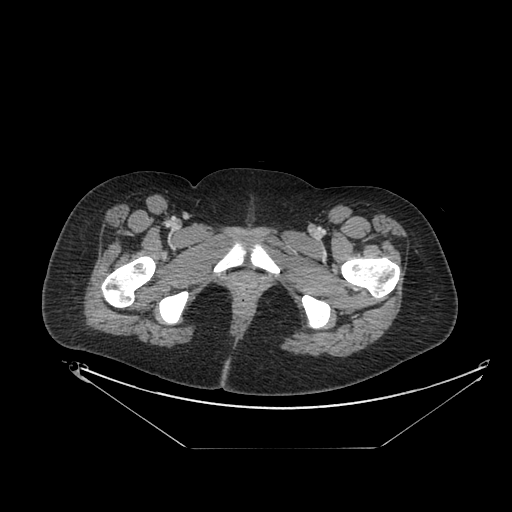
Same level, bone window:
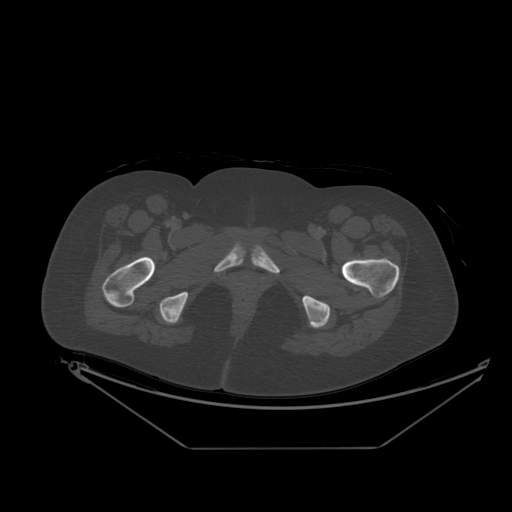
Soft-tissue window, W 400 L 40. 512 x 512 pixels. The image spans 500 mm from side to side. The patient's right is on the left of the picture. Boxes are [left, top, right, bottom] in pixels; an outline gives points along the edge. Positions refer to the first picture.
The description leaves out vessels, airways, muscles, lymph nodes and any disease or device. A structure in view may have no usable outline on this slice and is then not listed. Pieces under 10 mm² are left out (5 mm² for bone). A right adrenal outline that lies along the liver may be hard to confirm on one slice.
Transverse CT slice, girl aged 16, IV and oral contrast given.
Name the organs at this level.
Rectum, right proximal femur and left proximal femur.
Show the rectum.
Outline 239,293 251,294 255,298 253,310 247,321 237,321 233,318 232,303 235,296.
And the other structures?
Right proximal femur: outline 142,256 148,256 153,261 154,272 152,276 133,290 133,301 129,305 125,307 113,306 108,302 101,288 104,280 118,268
Left proximal femur: outline 382,258 396,264 398,266 399,273 394,287 380,297 374,296 368,288 348,281 342,274 342,265 349,260
Other bones: outline 184,291 187,292 188,296 177,321 174,323 167,322 163,319 160,314 159,303 168,296 172,296; outline 236,244 238,244 244,251 242,262 238,265 228,267 219,272 214,271 214,268 217,264 229,253; outline 257,245 262,248 279,268 278,273 273,273 252,263 252,253; outline 305,295 309,295 317,300 326,303 329,306 330,316 324,325 316,328 310,325 310,321 301,300
Skin surface: outline 227,168 284,172 318,188 375,186 410,202 433,229 453,278 457,317 447,338 375,377 335,391 304,397 244,397 221,389 183,387 111,359 69,349 52,338 42,317 42,287 62,227 87,192 110,178 129,172 166,172 197,182